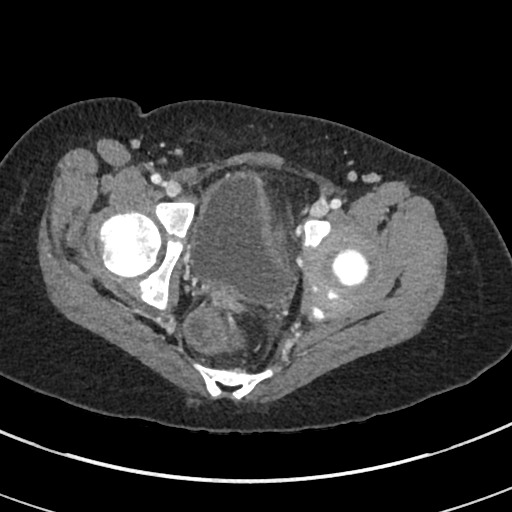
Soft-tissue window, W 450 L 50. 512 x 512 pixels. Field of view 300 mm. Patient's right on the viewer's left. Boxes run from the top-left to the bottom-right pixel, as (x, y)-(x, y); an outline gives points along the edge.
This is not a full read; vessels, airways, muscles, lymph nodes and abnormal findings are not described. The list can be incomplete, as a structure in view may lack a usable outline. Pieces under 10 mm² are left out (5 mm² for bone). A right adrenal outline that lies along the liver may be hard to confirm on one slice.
CT, axial slice, male, 7 years old, with contrast.
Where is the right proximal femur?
Outline (128, 212) (148, 217) (157, 228) (160, 236) (160, 247) (155, 255) (154, 263) (147, 270) (135, 276) (119, 275) (104, 266) (102, 262) (103, 243) (99, 237) (100, 227) (105, 220) (116, 214).
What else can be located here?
Large intestine: (182, 304)-(228, 355)
Urinary bladder: outline (235, 171) (253, 172) (265, 197) (269, 229) (281, 275) (275, 296) (267, 306) (256, 305) (199, 280) (191, 267) (192, 233) (203, 196) (212, 183)
Rectum: (226, 324)-(246, 355)
Left proximal femur: (333, 250)-(369, 285)
Other bones: outline (169, 240) (173, 242) (178, 241) (181, 244) (182, 248) (169, 276) (167, 301) (165, 307) (160, 309) (142, 299) (142, 292) (139, 284) (160, 267) (166, 256) (167, 243); (156, 202)-(194, 237); outline (195, 365) (199, 365) (204, 368) (212, 370) (222, 370) (227, 372) (235, 372) (238, 374) (242, 373) (248, 375) (255, 375) (261, 374) (267, 370) (270, 370) (271, 374) (261, 379) (250, 391) (239, 398) (237, 398) (233, 394) (243, 386) (242, 384) (239, 383) (235, 385) (229, 385) (216, 380) (215, 385) (220, 392) (217, 395) (213, 396) (209, 392) (202, 374); (304, 220)-(330, 247); (313, 308)-(323, 318); (328, 291)-(337, 298)
Skin surface: outline (100, 97) (125, 98) (146, 108) (187, 100) (221, 100) (315, 116) (355, 128) (440, 166) (473, 193) (510, 247) (510, 355) (472, 381) (405, 409) (342, 427) (270, 435) (197, 433) (136, 419) (103, 417) (2, 380) (1, 156) (49, 113) (74, 102)